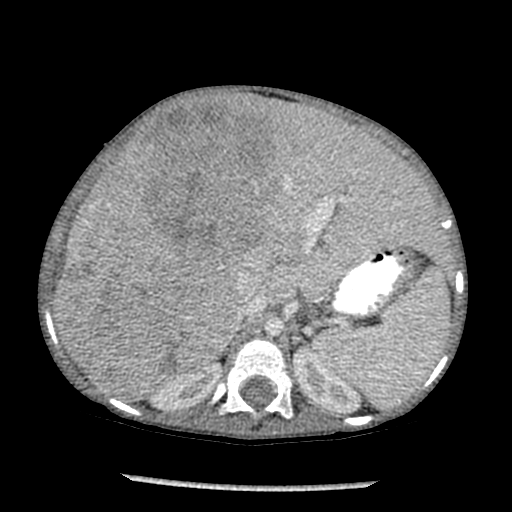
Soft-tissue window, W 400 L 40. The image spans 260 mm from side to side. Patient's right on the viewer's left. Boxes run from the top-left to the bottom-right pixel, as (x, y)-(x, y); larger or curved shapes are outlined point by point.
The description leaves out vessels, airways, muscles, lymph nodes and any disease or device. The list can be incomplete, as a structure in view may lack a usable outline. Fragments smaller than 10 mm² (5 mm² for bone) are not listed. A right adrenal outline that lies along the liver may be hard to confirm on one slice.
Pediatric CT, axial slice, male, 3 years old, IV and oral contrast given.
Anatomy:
| Organ or tissue | Where |
|---|---|
| Liver | outline (222, 91) (248, 92) (321, 110) (357, 128) (398, 156) (422, 181) (439, 213) (454, 256) (451, 285) (444, 269) (425, 250) (383, 245) (346, 269) (321, 299) (308, 299) (301, 289) (296, 288) (250, 317) (215, 359) (170, 376) (141, 397) (116, 395) (99, 386) (79, 367) (56, 326) (53, 299) (66, 263) (72, 223) (84, 198) (105, 168) (147, 117) (177, 100) |
| Right kidney | outline (215, 362) (221, 366) (221, 376) (211, 390) (196, 403) (174, 409) (163, 409) (153, 405) (149, 401) (151, 395) (169, 380) |
| Spinal canal | (240, 376)-(277, 407) |
| Left kidney | outline (302, 346) (311, 348) (328, 361) (359, 393) (361, 402) (355, 411) (345, 414) (331, 413) (316, 405) (304, 394) (297, 382) (293, 368) (293, 355) |
| Spleen | outline (432, 266) (441, 271) (449, 290) (451, 323) (447, 342) (431, 370) (413, 391) (396, 404) (377, 409) (319, 352) (314, 338) (337, 321) (359, 328) (378, 322) (386, 310) |
| Stomach | outline (390, 247) (412, 250) (427, 262) (397, 296) (376, 314) (358, 321) (335, 315) (330, 305) (344, 275) (378, 250) |
| Skeleton | (46, 314)-(56, 342); (110, 399)-(138, 414); (214, 384)-(225, 399); outline (257, 339) (274, 345) (281, 354) (283, 362) (281, 370) (291, 382) (289, 402) (292, 415) (290, 417) (284, 416) (277, 410) (269, 411) (266, 409) (277, 397) (278, 392) (277, 385) (273, 380) (261, 373) (247, 376) (238, 386) (237, 392) (239, 396) (251, 410) (225, 411) (222, 409) (228, 400) (228, 375) (235, 365) (238, 353) (246, 344); (346, 416)-(370, 425); outline (444, 356) (446, 357) (446, 360) (442, 368) (437, 375) (427, 385) (425, 385) (434, 369); (443, 221)-(450, 227); (456, 272)-(463, 291) |
| Outer skin contour | outline (220, 85) (292, 90) (354, 110) (405, 141) (425, 162) (443, 190) (457, 223) (465, 256) (465, 322) (455, 354) (443, 376) (425, 398) (404, 415) (360, 431) (313, 437) (246, 440) (179, 432) (112, 413) (79, 392) (53, 360) (40, 327) (38, 276) (50, 228) (66, 196) (103, 146) (145, 109) (185, 90) |